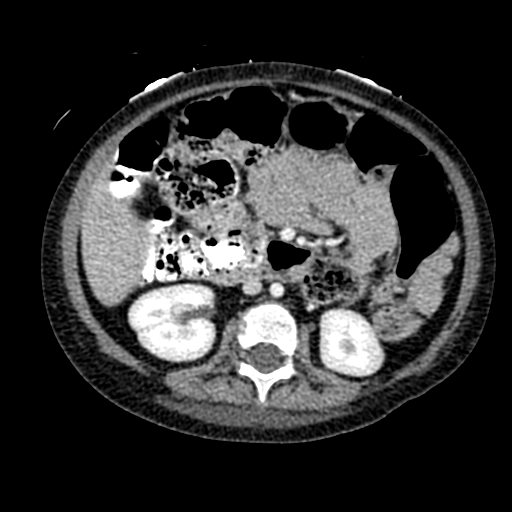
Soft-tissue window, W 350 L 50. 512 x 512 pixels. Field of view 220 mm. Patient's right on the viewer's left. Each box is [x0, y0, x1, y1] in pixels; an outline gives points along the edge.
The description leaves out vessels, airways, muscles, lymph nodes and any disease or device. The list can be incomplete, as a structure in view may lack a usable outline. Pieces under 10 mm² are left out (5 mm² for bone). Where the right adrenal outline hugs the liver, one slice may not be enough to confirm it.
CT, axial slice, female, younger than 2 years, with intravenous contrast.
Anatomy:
- Liver: outline 114,152 106,181 107,190 117,202 128,206 143,221 149,233 149,244 137,283 119,301 107,304 96,297 86,277 82,258 82,223 94,181
- Large intestine: outline 246,84 273,86 291,104 285,117 285,129 294,145 284,157 246,168 217,146 232,162 240,178 235,197 243,204 252,222 260,218 263,221 267,237 262,244 260,260 271,279 223,286 204,279 160,281 155,274 151,281 146,281 142,275 151,242 150,230 132,207 113,196 108,184 117,153 116,142 145,118 167,111 179,113 184,104 194,98; [301, 256, 365, 303]; outline 372,109 414,133 438,156 445,168 457,212 457,223 446,245 428,257 406,282 398,281 392,275 398,233 388,201 388,189 371,182 353,163 345,148 353,121 362,112; [372, 282, 423, 341]
- Right kidney: outline 183,283 209,286 216,300 212,305 179,305 175,310 177,322 184,325 192,318 210,320 215,325 215,338 209,350 201,357 170,361 154,355 138,341 128,322 127,313 133,301 141,294 161,286
- Small intestine: outline 297,145 314,152 342,151 368,183 385,190 395,244 376,258 375,269 364,272 348,258 352,255 350,236 340,224 333,223 330,234 296,225 271,225 244,199 248,192 247,172 282,160; outline 454,235 457,237 458,247 452,260 452,268 443,280 443,296 435,312 432,315 425,315 411,306 407,297 408,288 425,262 443,251 449,245
- Spinal canal: [250, 344, 279, 372]
- Duodenum: [262, 237, 314, 282]
- Stomach: outline 308,99 326,100 337,104 348,112 350,116 349,126 345,137 337,148 330,150 312,149 295,141 292,137 287,125 288,115 296,103
- Left kidney: outline 333,308 355,310 371,326 384,356 381,366 374,373 364,376 346,375 330,369 322,361 319,347 321,318 325,310
- Bones: [238, 304, 296, 355]; outline 289,360 293,372 287,378 280,378 274,381 267,389 263,401 260,399 260,393 256,383 249,376 241,374 239,372 240,365 243,363 250,365 260,373 268,374 285,366
- Skin surface: outline 254,61 296,62 344,70 376,82 412,105 451,140 470,166 482,190 493,227 493,294 481,334 466,359 440,383 374,423 314,441 242,443 211,440 167,429 122,409 94,389 72,365 52,330 42,293 40,252 47,211 64,172 93,133 137,93 162,78 196,68